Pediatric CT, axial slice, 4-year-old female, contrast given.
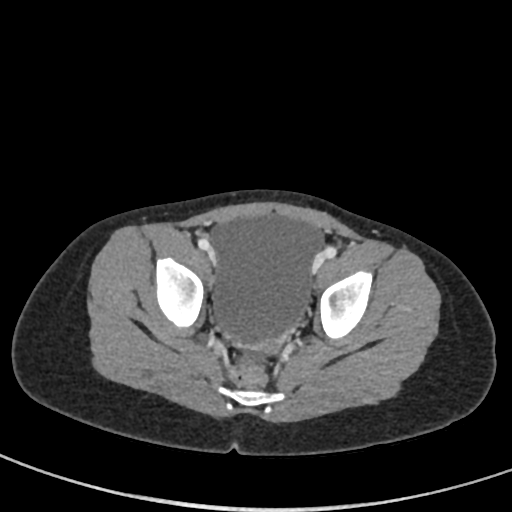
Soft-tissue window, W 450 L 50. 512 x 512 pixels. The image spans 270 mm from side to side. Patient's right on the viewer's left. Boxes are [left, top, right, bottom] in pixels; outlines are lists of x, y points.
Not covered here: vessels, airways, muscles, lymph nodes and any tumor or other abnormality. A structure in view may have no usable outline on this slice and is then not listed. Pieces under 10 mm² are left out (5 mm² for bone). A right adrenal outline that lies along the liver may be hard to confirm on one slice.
Structures:
- Urinary bladder: outline 256,215 279,215 313,224 321,230 323,242 311,261 310,288 298,319 279,335 244,342 229,334 215,314 214,289 219,263 211,235 224,222
- Rectum: outline 243,356 249,356 263,368 267,376 267,382 262,388 240,388 233,385 228,379 229,366
- Uterus and cervix: [262, 340, 281, 354]
- Skeleton: outline 165,258 171,258 190,270 202,284 203,294 200,308 197,317 188,326 176,325 165,315 158,303 156,266 159,259; outline 220,388 224,388 230,392 261,392 265,394 267,398 275,394 282,394 283,397 281,399 274,401 263,402 254,405 247,405 221,392 219,390; outline 359,271 371,274 371,284 364,312 358,322 345,335 332,338 325,332 322,325 320,313 321,297 330,286
- Outer skin contour: outline 248,189 290,190 317,196 406,232 447,257 471,283 493,326 495,372 480,404 449,427 403,443 320,457 253,458 186,453 128,441 59,417 28,396 12,366 11,348 16,323 39,279 80,233 125,211